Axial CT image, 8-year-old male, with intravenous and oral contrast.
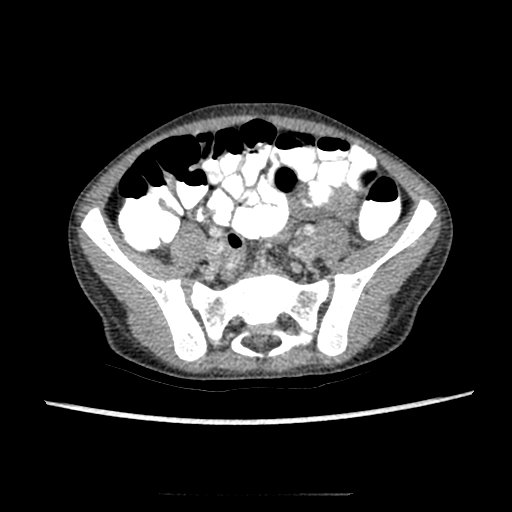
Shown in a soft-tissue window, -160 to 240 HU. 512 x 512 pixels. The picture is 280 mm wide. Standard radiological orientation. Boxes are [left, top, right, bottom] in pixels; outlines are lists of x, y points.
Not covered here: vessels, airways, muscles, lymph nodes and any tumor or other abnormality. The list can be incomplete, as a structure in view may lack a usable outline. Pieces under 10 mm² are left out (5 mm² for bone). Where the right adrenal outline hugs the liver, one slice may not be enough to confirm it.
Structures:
- Small intestine: outline 323,134 346,140 379,161 363,187 351,228 333,216 308,222 290,219 267,237 247,239 224,227 195,221 178,199 177,179 202,162 243,155 260,146 274,151 293,148 315,151
- Large intestine: outline 253,117 261,117 279,128 312,133 314,143 298,147 257,143 202,159 181,171 170,182 183,217 176,233 163,248 156,251 137,249 121,237 110,219 108,200 123,173 143,150 166,136 214,130; [203, 226, 245, 283]; [358, 170, 399, 239]
- Bones: outline 94,208 99,210 119,250 136,267 146,275 164,282 171,279 180,281 185,302 198,323 206,344 204,353 197,359 189,361 179,357 174,349 174,341 165,316 150,291 113,260 82,228 82,222; outline 266,274 287,278 301,285 327,281 327,295 316,311 315,328 309,332 284,311 272,322 254,325 236,314 223,327 221,336 216,340 212,339 200,312 193,306 193,285 198,282 211,290 219,291 245,278; [231, 333, 260, 355]; outline 276,330 290,336 296,337 300,336 302,333 306,333 309,334 311,338 306,343 300,342 294,344 288,350 280,354 270,355 269,352 279,347 282,343 282,339 277,334 274,333 274,331; outline 426,200 436,212 433,219 408,246 379,265 366,282 348,324 345,349 330,356 321,351 318,347 318,334 332,300 335,287 334,277 339,273 354,274 361,271 386,254 410,223 418,205
- Skin surface: outline 224,103 286,103 320,112 392,152 425,177 443,197 452,225 447,259 423,300 408,335 387,355 360,367 329,375 191,381 140,367 121,357 108,343 70,260 68,225 72,208 94,176 123,152 188,112